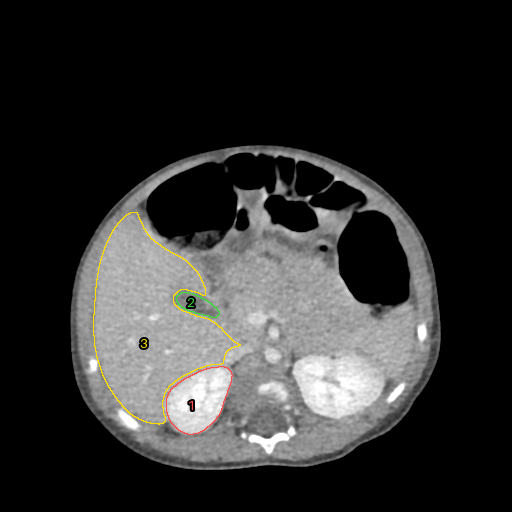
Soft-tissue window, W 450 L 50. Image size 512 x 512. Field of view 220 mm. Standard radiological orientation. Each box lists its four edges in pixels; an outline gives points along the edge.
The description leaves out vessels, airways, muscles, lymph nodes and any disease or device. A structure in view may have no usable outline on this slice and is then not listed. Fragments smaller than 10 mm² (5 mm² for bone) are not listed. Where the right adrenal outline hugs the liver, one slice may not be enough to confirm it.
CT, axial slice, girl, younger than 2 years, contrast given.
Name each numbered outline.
1: right kidney
2: gallbladder
3: liver
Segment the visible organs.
| Structure | Location |
|---|---|
| Spinal canal | left=250, top=406, right=284, bottom=436 |
| Liver | outline (130, 212) (137, 212) (150, 237) (185, 259) (203, 282) (205, 295) (181, 289) (173, 296) (174, 303) (184, 311) (215, 322) (240, 344) (226, 352) (223, 363) (198, 368) (171, 384) (162, 401) (165, 421) (159, 424) (138, 419) (121, 405) (102, 375) (94, 346) (93, 314) (100, 259) (112, 230) |
| Gallbladder | outline (181, 292) (192, 293) (207, 300) (217, 308) (219, 314) (216, 317) (211, 317) (189, 311) (181, 307) (176, 301) (176, 296) |
| Spleen | left=370, top=306, right=414, bottom=379 |
| Pancreas | left=228, top=290, right=264, bottom=337 |
| Duodenum | outline (221, 288) (227, 288) (232, 292) (232, 295) (227, 302) (227, 316) (239, 332) (249, 338) (256, 340) (252, 345) (245, 345) (237, 341) (222, 327) (220, 323) (221, 311) (209, 298) (211, 294) |
| Small intestine | outline (239, 150) (272, 151) (317, 163) (362, 189) (379, 204) (352, 213) (340, 226) (333, 243) (337, 279) (366, 316) (379, 326) (369, 344) (367, 357) (349, 352) (301, 352) (280, 316) (257, 291) (248, 288) (233, 291) (222, 286) (208, 292) (200, 272) (189, 258) (217, 249) (234, 229) (240, 192) (227, 167) (217, 158) |
| Large intestine | outline (208, 160) (216, 160) (225, 167) (237, 190) (235, 221) (228, 236) (217, 247) (195, 255) (181, 253) (150, 233) (140, 214) (139, 204) (146, 193) (162, 180); outline (367, 209) (381, 210) (393, 220) (410, 271) (411, 287) (407, 304) (379, 323) (373, 321) (345, 289) (335, 263) (335, 245) (340, 230) (354, 214) |
| Right kidney | outline (218, 366) (227, 367) (232, 374) (219, 415) (209, 426) (198, 433) (187, 434) (178, 430) (170, 422) (166, 412) (168, 392) (184, 378) (200, 370) |
| Left kidney | outline (345, 354) (354, 354) (368, 360) (385, 384) (380, 395) (362, 410) (342, 418) (324, 417) (307, 406) (294, 378) (293, 366) (299, 359) (309, 355) (336, 357) |
| Skeleton | left=89, top=359, right=97, bottom=371; left=118, top=410, right=138, bottom=429; outline (290, 427) (293, 428) (295, 433) (291, 435) (287, 440) (278, 441) (273, 446) (270, 453) (268, 453) (259, 443) (251, 442) (248, 439) (253, 434) (265, 439) (269, 439) (277, 433) (287, 433); left=259, top=382, right=286, bottom=399; left=387, top=383, right=404, bottom=402; left=418, top=324, right=426, bottom=341 |
| Outer skin contour | outline (240, 146) (281, 146) (312, 152) (370, 180) (413, 223) (433, 266) (441, 337) (437, 359) (425, 386) (390, 429) (323, 463) (239, 469) (186, 469) (159, 463) (121, 443) (94, 416) (74, 375) (70, 353) (72, 286) (84, 249) (102, 219) (121, 198) (159, 170) (191, 156) |